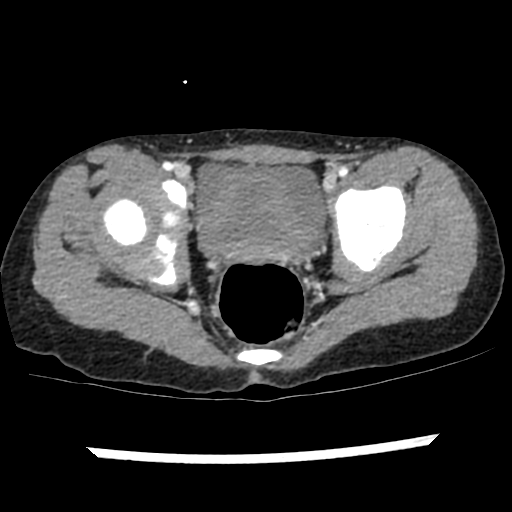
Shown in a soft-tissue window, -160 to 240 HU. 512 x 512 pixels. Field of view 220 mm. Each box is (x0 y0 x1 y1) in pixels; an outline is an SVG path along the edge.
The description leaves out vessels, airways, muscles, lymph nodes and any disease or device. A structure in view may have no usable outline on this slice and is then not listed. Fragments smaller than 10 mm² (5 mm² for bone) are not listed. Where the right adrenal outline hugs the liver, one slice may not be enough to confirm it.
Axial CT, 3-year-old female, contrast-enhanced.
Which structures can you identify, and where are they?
Right femoral head: (104 199 146 244)
Urinary bladder: outline M204 164L308 168L315 177L323 208L318 230L308 239L292 244L243 241L220 247L202 245L196 235L194 216L199 171Z
Rectum: outline M262 261L285 264L299 275L305 290V312L299 330L289 338L270 346H249L235 340L225 329L216 310V293L222 271L228 264Z
Uterus and cervix: (226 243 275 260)
Other bones: outline M160 235L166 236L170 241L175 242L176 244L171 260L175 273V280L173 283L170 284H161L151 279L159 277L166 269V266L161 259L159 257H156L159 253H161L156 246V241Z; (162 180 186 207); (164 212 177 225); (238 349 281 364); outline M382 186L395 187L401 192L405 205L402 235L395 246L385 253L372 269L365 271L349 260L341 249L335 204L339 196L349 189L374 190Z
Skin surface: outline M232 128L400 138L427 146L460 166L475 182L489 206L505 264L499 299L481 330L452 351L412 363L337 375L292 388L256 387L228 393H188L103 381L82 375L25 348L14 335L1 303L4 299L1 248L45 177L71 156L107 140Z